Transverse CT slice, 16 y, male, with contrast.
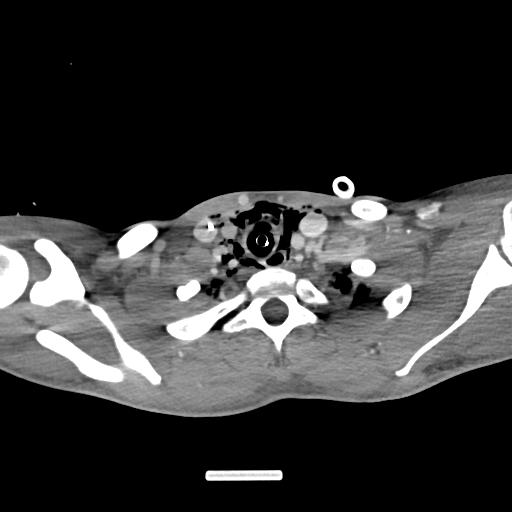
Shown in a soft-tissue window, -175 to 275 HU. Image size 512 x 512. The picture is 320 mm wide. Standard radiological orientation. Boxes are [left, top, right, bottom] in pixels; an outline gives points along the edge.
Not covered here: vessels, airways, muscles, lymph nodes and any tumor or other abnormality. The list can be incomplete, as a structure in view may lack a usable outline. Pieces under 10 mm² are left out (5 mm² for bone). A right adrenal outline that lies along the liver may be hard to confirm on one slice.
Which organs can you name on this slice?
Right lung, spinal canal, esophagus and left lung.
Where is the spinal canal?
At [263, 299, 287, 323].
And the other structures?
- Right lung: [211, 280, 219, 287]; outline 263,201 271,205 270,212 262,213 260,218 270,226 270,239 268,241 268,238 266,237 264,243 265,246 267,246 269,243 270,249 268,253 265,255 256,255 248,247 248,236 254,228 254,224 250,222 248,218 245,218 242,221 242,223 240,223 238,220 244,213 251,210 257,202; about 4.2 cm² on this slice
- Esophagus: [265, 251, 284, 267]
- Left lung: [334, 268, 352, 291]; [352, 284, 375, 307]; about 2.8 cm² on this slice
- Skeleton: [0, 245, 28, 308]; outline 39,239 51,241 71,261 84,288 83,299 85,303 79,304 77,300 63,299 52,305 43,306 31,302 30,291 34,284 46,279 51,272 51,266 47,259 34,247 35,242; outline 44,329 48,329 65,338 95,360 103,364 119,368 124,374 123,379 121,381 111,382 86,375 80,371 71,360 42,345 38,341 36,335 40,330; outline 89,304 99,306 107,314 120,337 130,347 143,355 159,375 161,378 159,383 153,384 139,372 125,367 112,333 93,314; [117, 225, 157, 258]; outline 240,294 244,294 244,299 236,307 218,318 205,333 193,340 181,340 173,336 167,330 168,324 200,314; [176, 279, 199, 301]; outline 274,292 278,295 293,295 301,306 315,316 315,321 313,323 308,322 293,327 281,341 279,350 276,348 273,340 259,328 248,327 238,331 224,330 224,326 246,309 257,297 267,298 260,306 260,311 264,320 271,326 281,325 288,316 288,306 273,293; outline 268,268 280,268 288,272 291,272 295,275 295,280 291,285 282,282 273,283 270,286 262,286 252,293 247,285 248,281 254,274; [296, 280, 326, 302]; [351, 199, 386, 222]; [351, 259, 375, 276]; [383, 284, 411, 318]; outline 491,244 495,246 499,255 510,266 510,284 494,288 464,322 425,351 412,364 406,374 397,375 396,372 402,369 421,347 444,332 460,317 466,306 475,275 486,258; [500, 202, 511, 260]
- Outer skin contour: outline 500,174 510,174 511,177 510,360 467,371 396,399 373,402 283,399 242,413 214,417 147,411 47,387 1,371 1,216 42,215 74,220 104,230 118,230 147,220 177,216 205,200 231,192 301,190 335,195 344,200 362,196 408,200 453,184